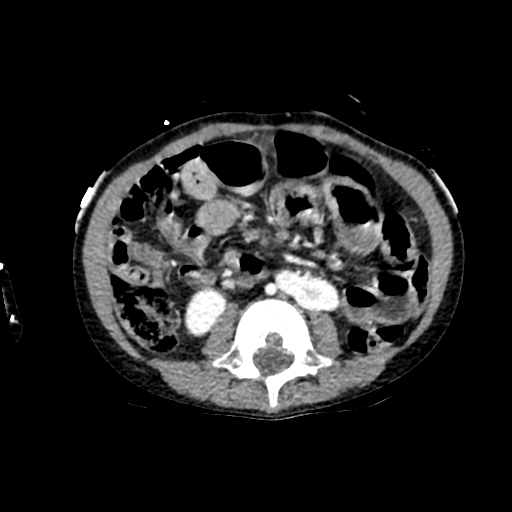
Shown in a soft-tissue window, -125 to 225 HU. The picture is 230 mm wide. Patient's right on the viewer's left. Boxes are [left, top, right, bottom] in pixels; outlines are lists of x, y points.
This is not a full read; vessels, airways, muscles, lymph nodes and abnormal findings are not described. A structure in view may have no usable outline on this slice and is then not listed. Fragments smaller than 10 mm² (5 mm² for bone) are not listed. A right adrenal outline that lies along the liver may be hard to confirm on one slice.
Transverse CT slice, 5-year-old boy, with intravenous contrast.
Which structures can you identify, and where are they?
| Organ or tissue | Where |
|---|---|
| Small intestine | outline 223,139 241,140 259,147 268,171 264,183 254,193 242,194 226,189 216,192 218,198 235,204 239,215 228,229 213,236 205,247 206,267 217,274 215,283 192,287 178,277 178,267 192,260 161,235 156,226 155,209 150,204 146,207 144,219 131,223 129,228 135,240 153,246 164,255 162,283 139,283 115,274 107,259 108,232 116,208 129,186 163,158 197,143; [223, 248, 270, 289]; [269, 180, 322, 227]; outline 328,175 356,183 380,210 397,210 409,225 416,250 409,276 413,310 406,320 368,325 353,323 347,317 342,301 344,290 351,285 370,286 372,274 384,270 386,263 379,245 370,253 357,253 348,250 336,237 322,196 322,180 |
| Large intestine | outline 111,274 130,283 157,284 166,288 171,298 174,328 178,337 175,348 164,353 157,353 130,336 120,322 112,304 108,284; outline 279,130 312,136 322,144 330,156 341,154 364,165 373,176 373,193 369,193 358,182 332,172 305,178 280,176 275,169 276,159 272,142 273,133; [346, 324, 404, 353]; [411, 253, 429, 315] |
| Right and left kidneys | [185, 288, 226, 336]; [275, 271, 339, 310] |
| Skeleton | outline 269,300 285,302 294,308 304,321 312,349 317,355 331,361 314,374 307,373 284,382 277,391 277,403 274,406 270,405 266,379 287,369 295,358 281,344 275,347 262,346 253,353 252,361 259,372 255,378 241,378 225,367 213,365 234,344 238,325 248,308 255,303 |
| Outer skin contour | outline 305,110 327,113 365,136 406,152 431,169 446,186 461,227 464,263 459,298 443,335 415,367 395,381 355,399 290,418 254,419 223,415 162,398 135,385 116,371 99,352 78,307 73,277 73,244 76,219 85,194 100,175 127,153 189,120 221,112 |